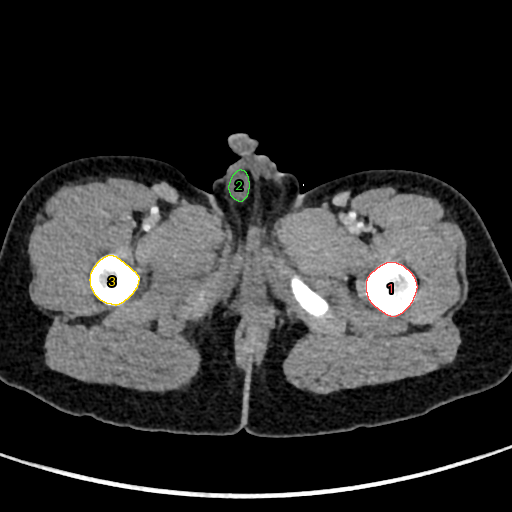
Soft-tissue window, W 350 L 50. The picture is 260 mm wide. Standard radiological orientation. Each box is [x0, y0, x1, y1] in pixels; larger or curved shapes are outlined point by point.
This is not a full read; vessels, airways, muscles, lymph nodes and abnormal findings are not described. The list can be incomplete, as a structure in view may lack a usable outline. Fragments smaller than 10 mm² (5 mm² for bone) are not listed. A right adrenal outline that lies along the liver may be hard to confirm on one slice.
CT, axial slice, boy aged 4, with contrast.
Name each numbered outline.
1: left proximal femur
2: gonad (testis)
3: right proximal femur
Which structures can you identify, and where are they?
The right proximal femur is at [89, 255, 139, 305]; about 4.7 cm² on this slice. Gonad (testis): [228, 169, 249, 201]; about 1.4 cm² on this slice. The left proximal femur is at [366, 262, 417, 316]; about 5.5 cm² on this slice. Other bones: outline 294,278 298,279 326,303 327,309 324,313 319,316 316,316 307,311 300,304 296,299 292,288 292,280. Outer skin contour at outline 238,136 250,138 266,156 294,177 302,194 340,176 375,169 426,174 462,194 480,216 503,261 510,268 510,378 491,389 408,421 294,438 181,435 129,429 64,413 1,384 1,236 28,189 45,173 65,162 89,156 130,155 165,162 199,189 210,193 213,182 226,173 231,145.